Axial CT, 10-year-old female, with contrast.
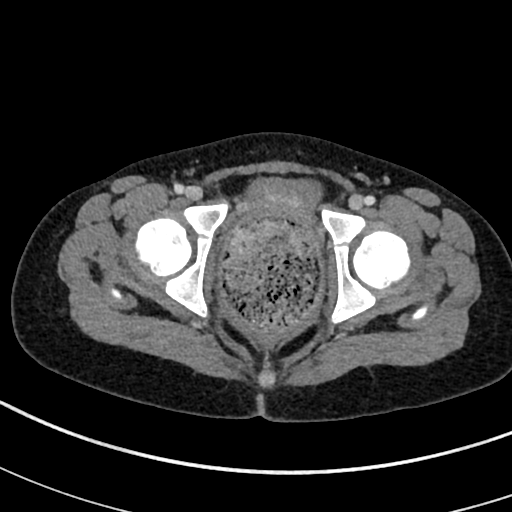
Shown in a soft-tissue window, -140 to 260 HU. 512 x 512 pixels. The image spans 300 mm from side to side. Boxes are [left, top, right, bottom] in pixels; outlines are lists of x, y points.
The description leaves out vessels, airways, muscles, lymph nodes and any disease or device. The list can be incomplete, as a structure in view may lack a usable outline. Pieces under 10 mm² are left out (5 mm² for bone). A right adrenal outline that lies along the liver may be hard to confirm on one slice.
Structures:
The upper right femur is at [110, 288, 121, 299]; outline 160,218 168,218 181,225 185,230 186,239 191,248 191,254 187,262 179,270 165,276 153,273 148,265 139,260 135,250 139,228 146,222; area 8.9 cm². Rectum at outline 259,209 280,210 307,222 319,240 325,271 324,294 310,321 294,333 271,341 250,336 234,322 220,300 216,279 218,255 225,232 238,218; area 39.8 cm². The bladder is at [249, 177, 322, 206]; area 5.6 cm². Upper left femur at outline 375,231 388,231 402,238 407,246 410,261 405,275 383,289 373,287 361,280 352,262 354,252 362,239; [412, 303, 428, 319]; area 9.4 cm². Remaining bones: outline 222,203 227,205 227,211 222,222 213,232 205,260 202,294 206,306 206,314 202,316 170,296 165,289 166,283 195,263 197,258 197,240 199,237 206,237 195,230 186,219 184,211 193,206; outline 324,209 359,216 363,219 365,225 360,231 349,242 340,244 346,245 348,248 347,267 350,276 375,298 373,305 370,307 337,322 332,320 338,297 337,265 334,241 322,221 322,211. Body surface (skin): outline 254,132 304,134 393,162 433,180 475,209 510,251 510,374 472,393 426,407 346,421 280,424 263,419 204,419 129,403 66,379 38,364 24,351 12,326 12,284 31,234 57,202 71,192 144,158.